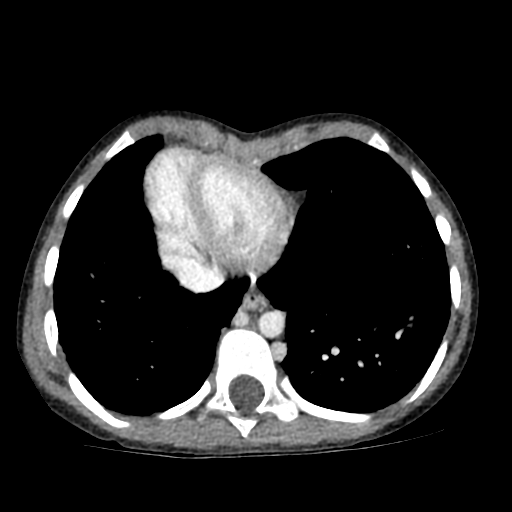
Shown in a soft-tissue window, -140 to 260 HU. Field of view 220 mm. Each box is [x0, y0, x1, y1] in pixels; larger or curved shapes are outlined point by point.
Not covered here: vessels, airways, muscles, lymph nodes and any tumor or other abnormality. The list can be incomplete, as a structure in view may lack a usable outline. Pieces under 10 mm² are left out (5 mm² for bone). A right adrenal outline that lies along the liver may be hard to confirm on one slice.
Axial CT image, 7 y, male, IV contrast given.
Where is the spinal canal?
Outline 240,377 252,378 256,380 262,388 262,397 260,401 251,407 239,407 233,402 230,396 230,387 232,383 237,378.
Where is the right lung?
Outline 151,136 159,136 161,144 143,167 141,199 149,216 160,269 170,275 180,288 192,294 213,292 227,282 246,282 246,289 229,322 219,329 209,372 199,388 166,409 142,414 124,413 99,401 69,363 60,342 54,309 54,280 68,223 86,189 115,156.
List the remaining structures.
- Left lung: outline 334,138 350,138 383,152 409,177 433,220 443,245 449,277 449,317 431,361 405,394 373,411 324,407 304,398 296,390 282,365 288,354 288,312 274,306 258,284 286,250 307,192 306,189 281,185 263,170 263,166 316,142 with a hole 410,315 414,316 413,326 406,328 396,340 393,334 with a hole 334,344 340,352 323,361 321,355
- Heart: outline 176,145 193,146 227,156 261,173 290,194 295,205 293,222 277,259 266,271 255,276 227,277 214,287 194,291 165,268 143,188 145,173 152,159 162,150
- Esophagus: [242, 289, 266, 311]
- Bones: [43, 246, 58, 285]; [44, 310, 57, 355]; [63, 185, 83, 217]; outline 70,374 72,374 79,381 86,391 109,414 116,419 127,422 128,425 124,427 113,426 104,421 86,407 76,397 70,387 68,381; [106, 132, 133, 157]; outline 206,381 209,383 210,389 197,405 183,414 173,418 163,419 159,416 169,409 191,398; outline 239,329 256,333 267,344 275,369 275,385 284,398 291,398 281,385 286,378 294,391 311,404 329,410 361,414 368,418 362,422 329,420 298,406 296,417 289,421 280,419 271,411 260,413 256,408 264,398 264,387 257,378 247,373 240,373 229,382 228,396 234,411 209,408 207,405 217,390 216,375 222,340 228,332; [228, 416, 255, 437]; [369, 133, 388, 151]; outline 444,342 446,343 445,354 433,379 415,399 409,401 420,385 438,350; [412, 170, 430, 197]; [436, 215, 450, 243]; [450, 266, 460, 307]
- Skin surface: outline 156,110 192,112 244,130 267,128 316,114 360,116 390,131 425,165 448,194 461,218 473,254 478,287 476,325 467,359 452,385 429,409 387,435 346,449 297,455 204,458 151,455 129,450 83,431 51,407 28,371 17,339 18,302 30,253 50,207 87,153 122,122